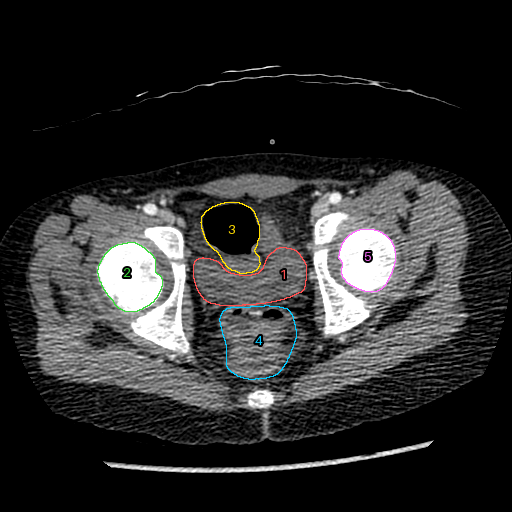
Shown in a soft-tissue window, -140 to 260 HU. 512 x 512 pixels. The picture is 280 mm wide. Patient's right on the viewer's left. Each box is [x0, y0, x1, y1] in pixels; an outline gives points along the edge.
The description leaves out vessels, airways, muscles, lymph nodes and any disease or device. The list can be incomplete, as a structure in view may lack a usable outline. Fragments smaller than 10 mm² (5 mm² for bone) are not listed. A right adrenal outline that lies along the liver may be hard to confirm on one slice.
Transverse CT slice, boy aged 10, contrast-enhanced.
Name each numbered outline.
1: bladder
2: head of the right femur
3: large bowel
4: rectum
5: head of the left femur
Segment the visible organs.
- Small bowel: [259, 215, 282, 251]
- Large bowel: outline 224,202 242,203 255,213 259,224 259,238 254,250 259,256 260,264 252,272 239,273 228,268 204,237 200,222 201,216 212,206
- Bladder: outline 279,247 296,250 306,264 305,286 301,292 276,301 245,305 210,303 198,292 193,278 193,264 196,259 210,258 218,261 231,273 250,275 257,273 263,267 267,256
- Rectum: outline 264,305 279,306 290,311 296,338 286,363 277,374 258,379 243,378 226,366 226,345 219,318 226,308
- Head of the right femur: outline 127,242 135,242 153,255 155,271 162,278 161,289 154,301 137,311 124,311 118,308 103,289 97,273 98,265 104,254 111,247
- Head of the left femur: outline 359,229 378,230 385,234 394,246 395,262 392,272 386,284 377,291 371,292 358,289 347,283 341,274 342,263 338,258 341,244 349,234
- Remaining bones: outline 173,263 183,264 185,269 181,305 182,331 188,343 188,348 185,352 163,347 146,339 136,334 131,326 133,321 161,305 170,296 175,280 172,269; [145, 226, 183, 258]; [247, 391, 273, 407]; [314, 212, 346, 244]; outline 321,249 328,251 326,265 330,276 356,298 363,300 365,308 369,311 368,316 359,323 338,333 325,332 326,313 314,265 314,254
- Body surface (skin): outline 256,152 410,160 453,172 476,186 510,228 511,239 510,299 495,344 480,375 466,387 426,407 338,433 284,444 181,447 145,435 75,423 58,415 40,393 22,359 1,298 1,233 35,202 79,184 201,158